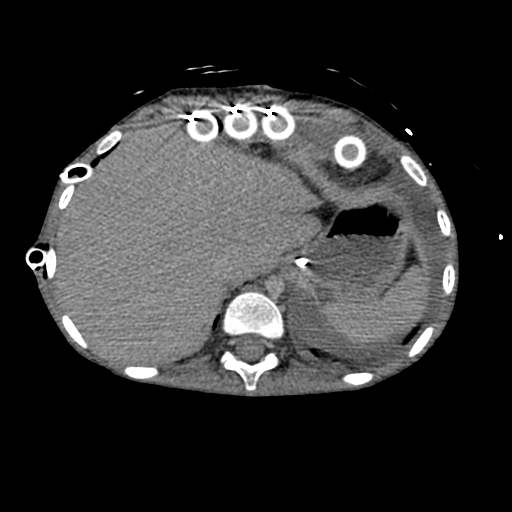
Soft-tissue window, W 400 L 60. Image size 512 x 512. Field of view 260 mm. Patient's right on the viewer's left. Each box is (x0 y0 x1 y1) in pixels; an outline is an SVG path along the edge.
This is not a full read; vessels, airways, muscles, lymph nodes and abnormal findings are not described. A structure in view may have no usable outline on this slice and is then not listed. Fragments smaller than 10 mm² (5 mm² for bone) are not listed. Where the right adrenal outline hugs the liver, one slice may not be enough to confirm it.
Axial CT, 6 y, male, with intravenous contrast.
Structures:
[{"structure": "spinal canal", "location": ["(235 334 264 360)"]},
{"structure": "left lung", "location": ["(405 328 416 340)"]},
{"structure": "heart", "location": ["outline M303 115L328 120L361 134L369 145L367 159L356 167L345 168L331 165L309 154L297 144L293 136L294 123Z"]},
{"structure": "liver", "location": ["outline M163 125L182 129L194 142L225 144L255 158L289 168L319 196L321 202L316 211L323 222L312 238L303 245L288 249L271 270L234 286L215 308L209 329L195 349L170 362L150 366L108 359L96 352L59 301L54 279L58 266V225L78 189L126 139Z"]},
{"structure": "spleen", "location": ["outline M415 264L421 268L425 277L424 302L413 322L395 337L377 343L355 341L339 334L323 316L321 307L328 301L364 304L377 300Z"]},
{"structure": "stomach", "location": ["outline M373 197L395 201L409 229L402 265L383 291L371 299L353 301L287 268L286 257L314 241L342 206Z"]},
{"structure": "bones", "location": ["(43 250 56 277)", "(59 186 73 208)", "(62 315 86 347)", "(98 131 121 153)", "(125 367 156 378)", "outline M226 352L231 354L237 361H241L250 366L258 364L263 361L267 355L273 354L276 358V364L273 367L263 371L255 380L253 388L248 389L245 385L244 379L237 371L225 367L224 362L222 361V357Z", "(224 293 282 338)", "(344 373 371 384)", "(401 156 425 185)", "(409 327 432 355)", "(438 211 450 235)", "(443 266 454 293)"]},
{"structure": "skin surface", "location": ["outline M238 85H266L316 94L356 108L409 144L439 186L457 237L455 302L435 342L417 361L399 373L361 389L307 395L237 396L176 389L126 379L88 360L69 344L52 318L41 295L32 258L59 177L109 128L144 102L177 88Z"]}]